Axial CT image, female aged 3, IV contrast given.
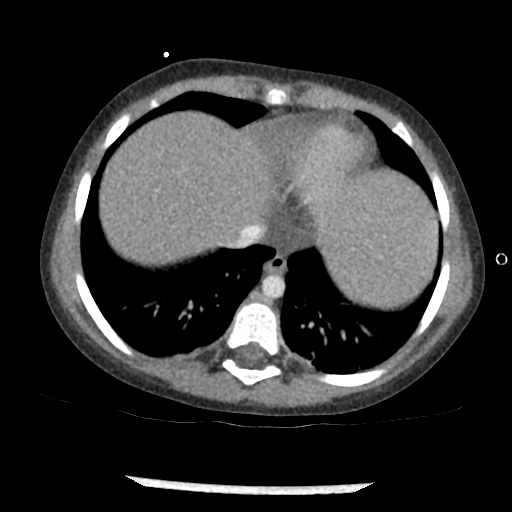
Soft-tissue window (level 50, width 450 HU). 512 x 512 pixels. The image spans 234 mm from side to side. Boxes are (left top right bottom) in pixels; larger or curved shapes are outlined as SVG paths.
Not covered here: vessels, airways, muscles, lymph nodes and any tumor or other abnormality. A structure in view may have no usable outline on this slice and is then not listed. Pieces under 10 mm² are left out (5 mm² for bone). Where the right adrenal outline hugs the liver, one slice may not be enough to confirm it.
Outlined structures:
| Label | Position |
|---|---|
| Right lung | outline M97 179V221L101 236L110 254L135 276L154 279L168 276L221 250L264 246L273 251L272 256L261 263L259 278L239 302L223 332L212 341L188 351L152 355L131 345L106 318L90 290L82 262V219L91 187Z with a hole M159 294L165 301L161 303L156 317L152 318L151 308L139 307Z with a hole M190 294L194 300V316L186 330L180 332L178 330L185 319L177 322L176 318Z; outline M200 92L214 94L224 98L243 100L263 107L264 111L258 117L242 125H235L221 115L200 107L172 109L160 113L141 123L140 122L146 115L175 98L190 93Z |
| Left lung | outline M308 251L318 257L325 279L337 295L335 304L353 311L358 317L352 322L379 344L386 338L371 331L363 323V316L402 314L431 286L427 304L416 325L390 355L368 367L359 363L350 373H337L326 371L315 363L317 349L299 353L286 342L282 308L286 276L290 271L288 260L294 254Z with a hole M316 308L328 321L345 327L348 334L345 343L336 332H330L325 348L316 327L313 330L299 328L303 321L311 318L319 322Z; outline M361 113L368 114L376 118L411 150L427 176L431 189L430 196L411 175L401 169L393 167L385 161L380 150L376 134L360 116Z |
| Heart | outline M326 109L344 110L359 118L373 136L376 154L370 167L361 174L296 207L277 192L268 155L244 127L275 116Z |
| Esophagus | (263 255 286 273) |
| Liver | outline M181 110H200L222 119L264 152L272 172L277 199L275 210L261 237L245 247L220 245L173 265L141 267L116 254L103 234L98 209L102 174L112 153L135 130L159 116Z; outline M377 168L396 170L418 185L428 198L438 224L437 256L428 284L415 299L395 309L363 306L343 293L324 263L316 243V229L307 210L312 202Z |
| Skeleton | (75 173 90 221); outline M78 274L83 279L100 313L117 337L130 352L129 353H126L114 345L98 327L90 315L77 288L76 276Z; (104 116 129 146); outline M226 360H231L237 367L241 369L264 370L268 366H273L277 368L280 372L276 375L258 380L251 384H246L224 367L223 363Z; (228 303 277 354); (268 89 285 103); outline M375 370L383 371L371 381L357 386H339L322 380V378H324L327 375H349Z; (393 122 411 144); outline M446 263L449 266V276L444 296L431 321L422 331L419 332L422 324V318L432 297L440 277L442 268Z; outline M434 174L438 177L441 182L448 200L449 218L445 228L440 217L436 195L434 191Z |
| Outer skin contour | outline M198 58L255 62L334 74L373 84L413 107L442 141L461 178L477 223L485 260L484 282L477 307L459 336L425 373L402 390L363 409L339 415L262 417L210 411L149 393L114 377L86 357L59 325L44 292L40 249L50 203L70 155L96 115L119 92L168 64Z |